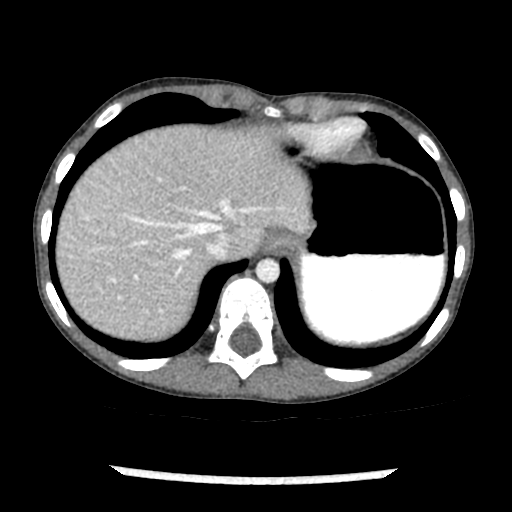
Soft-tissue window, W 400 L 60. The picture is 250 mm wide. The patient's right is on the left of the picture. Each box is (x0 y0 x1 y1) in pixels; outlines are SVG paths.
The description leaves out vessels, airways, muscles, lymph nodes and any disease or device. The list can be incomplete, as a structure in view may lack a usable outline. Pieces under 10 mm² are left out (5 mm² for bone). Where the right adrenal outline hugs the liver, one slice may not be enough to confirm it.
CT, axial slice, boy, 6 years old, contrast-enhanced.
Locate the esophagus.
Outline M272 233H285L296 236L297 243L295 248H281L275 252L269 253L264 251L263 246L265 239Z.
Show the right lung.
Outline M157 94L190 96L209 108L229 110L234 114L218 121L160 123L140 129L116 141L93 158L75 178L65 196L55 224V208L62 181L82 149L101 128L129 106Z; outline M239 262H243L244 266L238 271L232 272L222 283L213 312L201 334L188 347L176 353L161 357L155 355L150 357H131L111 349L93 338L86 330L87 327L92 332H96L105 338L124 344H135L138 346L163 344L174 339L190 325L198 308L206 277L221 266Z.
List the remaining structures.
- Spinal canal: outline M243 326L252 328L259 338V344L257 349L254 353L248 356H242L236 353L232 349L230 343L232 333L237 328Z
- Heart: outline M341 116L359 118L370 127L375 140V150L372 154L351 159L321 157L312 153L299 142L284 137L280 133L281 127L288 122L322 121Z
- Liver: outline M169 126L276 127L280 137L276 143L277 153L299 174L307 191V230L302 234L282 225H267L249 254L219 261L206 270L193 309L177 331L158 340L127 339L94 327L70 303L58 273V231L74 186L92 164L138 134Z
- Stomach: outline M284 139L296 142L321 159L377 160L393 164L417 175L434 191L443 219V274L433 304L413 326L383 339L355 345L333 343L310 327L301 300L298 257V249L310 228V198L301 173L278 149V143Z
- Bones: (41 210 51 242); (46 282 69 325); (55 154 74 182); (95 104 120 127); outline M146 359L167 360L163 365L157 369L146 371L131 370L125 368L119 363L122 360Z; outline M242 278L257 282L268 297L273 321L270 330L271 349L276 357L273 363L259 365L245 378H242L230 365L209 359L215 349L216 338L220 330V306L223 294L232 282Z with a hole M246 312L247 319L260 336L262 347L259 351L243 358L227 343L230 334L243 320Z; (266 107 279 115); outline M326 368L361 370L370 372L371 375L365 379L353 382L340 381L335 380L327 375L325 372Z; (419 134 439 159); (422 309 448 345); (450 189 464 219); (454 246 464 277)
- Skin surface: outline M170 78L225 80L272 94H364L401 108L429 130L463 186L469 203L473 238L471 264L457 308L446 331L431 349L397 375L368 389L327 401L280 404L181 397L148 389L107 371L62 333L44 305L38 283L34 218L44 182L65 145L106 102L134 86Z